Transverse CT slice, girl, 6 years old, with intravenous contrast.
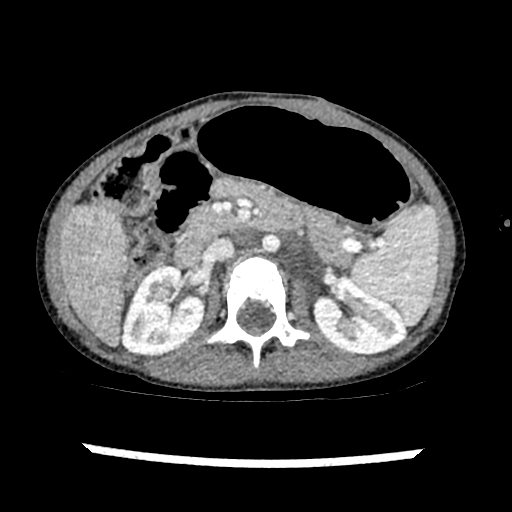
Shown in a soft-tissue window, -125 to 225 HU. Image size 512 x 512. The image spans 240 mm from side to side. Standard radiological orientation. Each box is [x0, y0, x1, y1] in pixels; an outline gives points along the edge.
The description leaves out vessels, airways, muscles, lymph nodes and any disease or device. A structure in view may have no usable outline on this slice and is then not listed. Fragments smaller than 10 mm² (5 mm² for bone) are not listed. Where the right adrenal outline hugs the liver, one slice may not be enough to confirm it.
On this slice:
| Label | Position |
|---|---|
| Liver | outline 78,203 95,203 111,209 121,218 125,228 127,243 122,312 118,342 114,347 99,339 82,322 64,287 59,260 60,235 69,210 |
| Large bowel | outline 188,123 193,124 191,141 167,151 149,170 151,198 147,216 155,231 167,239 171,262 146,272 131,295 127,295 129,237 125,221 115,209 92,201 88,188 112,162 137,143 157,132 |
| Right kidney | outline 168,266 181,272 169,306 173,309 183,299 198,296 204,304 201,322 188,339 166,353 156,356 132,353 121,342 124,321 132,298 149,273 |
| Small bowel | outline 187,144 213,172 257,184 299,204 303,222 301,230 297,231 281,215 266,210 245,196 237,196 210,199 200,204 190,213 181,233 175,237 157,231 149,216 153,193 151,170 166,154 |
| Duodenum | outline 216,233 218,235 201,252 199,261 197,263 184,268 178,267 174,264 174,252 186,235 193,237 205,237; [249, 217, 281, 232] |
| Pancreas | [187, 206, 235, 236]; outline 303,205 334,219 339,224 346,239 344,249 353,254 353,260 350,265 332,265 324,261 318,255 308,231 302,209 |
| Stomach | outline 254,102 291,108 372,133 405,164 415,187 411,201 380,227 364,229 259,183 219,173 197,150 195,131 202,121 222,110 |
| Vertebral canal | [238, 302, 274, 334] |
| Left kidney | outline 342,276 347,276 366,294 386,302 397,310 406,330 403,340 379,353 359,354 339,347 323,335 314,319 314,304 319,296 325,295 333,299 347,318 352,318 355,314 335,294 334,283 |
| Spleen | outline 415,203 426,203 432,208 439,230 439,247 431,301 420,319 409,327 393,303 361,288 352,278 350,269 359,256 384,246 385,230 |
| Bone | outline 249,258 262,258 276,267 285,293 287,321 294,329 307,334 306,338 299,338 291,345 284,344 276,336 270,337 261,345 257,363 254,361 252,347 245,340 239,339 233,342 212,340 212,337 225,325 228,317 227,292 231,274 237,265 with a hole 247,297 268,301 276,315 270,329 260,336 246,333 236,321 236,312 |
| Body surface (skin) | outline 231,92 306,95 341,106 403,140 429,163 445,184 462,225 463,268 441,331 424,351 407,364 374,379 317,391 184,391 153,385 99,365 74,348 54,324 38,286 36,245 46,208 62,183 94,153 133,128 181,104 |